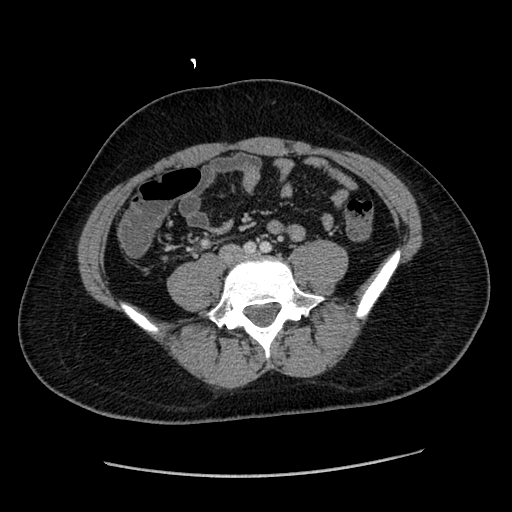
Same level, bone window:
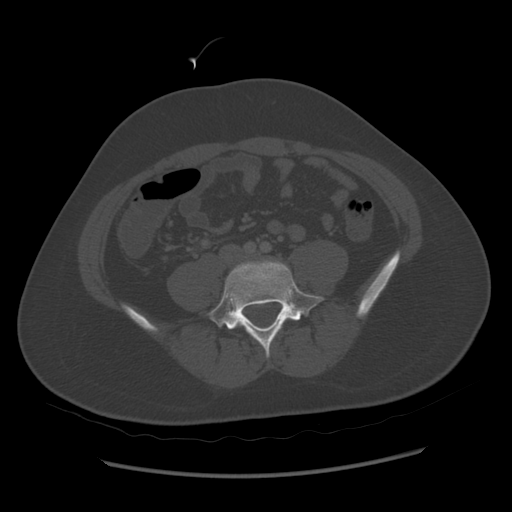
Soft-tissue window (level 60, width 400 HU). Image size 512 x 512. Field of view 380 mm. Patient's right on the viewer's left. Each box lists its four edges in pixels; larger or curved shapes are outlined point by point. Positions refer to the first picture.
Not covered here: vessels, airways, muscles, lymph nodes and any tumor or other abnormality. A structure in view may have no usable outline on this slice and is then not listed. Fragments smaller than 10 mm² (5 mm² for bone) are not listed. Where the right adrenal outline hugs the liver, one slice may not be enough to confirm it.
Pediatric CT, axial slice, 16-year-old boy, IV contrast given.
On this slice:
[{"structure": "large bowel", "location": ["outline (188, 166) (200, 169) (201, 176) (198, 183) (192, 190) (174, 201) (155, 231) (145, 253) (140, 258) (132, 257) (121, 247) (117, 232) (119, 222) (137, 188) (146, 180) (153, 179) (164, 172)", "left=345, top=196, right=373, bottom=242"]},
{"structure": "small bowel", "location": ["outline (239, 152) (253, 154) (260, 160) (260, 176) (253, 195) (246, 191) (245, 174) (243, 171) (217, 171) (211, 183) (201, 193) (199, 206) (205, 212) (207, 221) (212, 228) (231, 217) (234, 219) (233, 223) (230, 229) (223, 234) (191, 225) (180, 211) (180, 202) (200, 185) (202, 181) (202, 166) (206, 166) (212, 158) (229, 158)", "outline (280, 156) (286, 157) (294, 165) (285, 180) (283, 180) (280, 170) (274, 162) (274, 159)", "outline (309, 156) (316, 156) (328, 164) (343, 170) (356, 184) (357, 187) (355, 189) (348, 190) (347, 196) (340, 207) (336, 206) (332, 201) (331, 197) (334, 193) (342, 189) (344, 186) (321, 169) (308, 165) (304, 161) (304, 159)", "left=321, top=213, right=333, bottom=232"]},
{"structure": "bone", "location": ["outline (124, 306) (128, 306) (142, 315) (156, 328) (151, 330) (140, 325) (128, 314)", "outline (265, 260) (284, 264) (301, 292) (323, 298) (311, 307) (307, 314) (302, 313) (298, 320) (287, 318) (283, 322) (270, 343) (267, 357) (262, 345) (242, 325) (238, 324) (231, 329) (224, 323) (219, 326) (209, 314) (220, 302) (226, 278) (236, 266) with a hole (272, 301) (279, 302) (281, 309) (272, 324) (267, 327) (254, 325) (242, 313) (247, 305)", "outline (397, 252) (399, 253) (398, 262) (385, 286) (374, 300) (367, 312) (363, 315) (358, 315) (358, 306) (367, 289) (386, 263)"]},
{"structure": "body surface (skin)", "location": ["outline (258, 78) (302, 84) (337, 100) (415, 159) (453, 198) (479, 239) (489, 273) (487, 309) (467, 350) (445, 375) (415, 393) (376, 405) (312, 413) (160, 425) (105, 417) (59, 396) (42, 383) (24, 357) (18, 336) (18, 313) (40, 249) (94, 157) (124, 120) (162, 96) (190, 88)"]}]